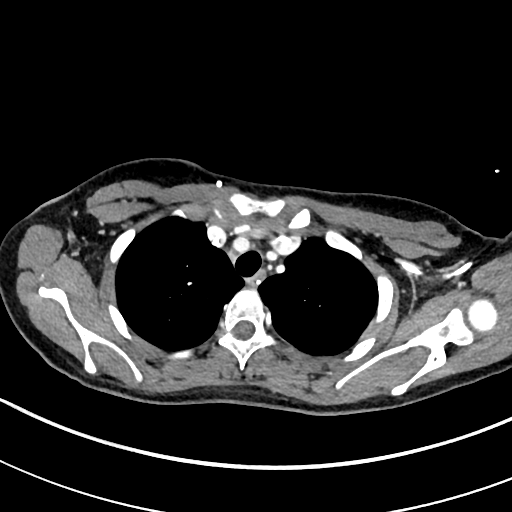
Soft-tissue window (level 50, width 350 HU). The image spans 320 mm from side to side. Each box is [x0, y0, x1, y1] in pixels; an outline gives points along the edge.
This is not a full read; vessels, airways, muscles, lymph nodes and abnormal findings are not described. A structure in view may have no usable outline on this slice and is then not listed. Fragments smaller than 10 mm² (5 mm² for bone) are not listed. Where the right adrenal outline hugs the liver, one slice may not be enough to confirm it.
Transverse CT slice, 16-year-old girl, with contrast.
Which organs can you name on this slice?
Right lung, vertebral canal, esophagus and left lung.
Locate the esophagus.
At [245, 268, 266, 287].
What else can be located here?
- Right lung: outline 173,217 201,223 210,244 225,254 234,270 237,260 243,260 243,272 238,274 243,284 221,308 213,332 200,343 180,349 160,347 138,334 124,318 116,292 116,272 126,249 149,226
- Vertebral canal: [233, 320, 254, 340]
- Left lung: outline 310,238 353,257 377,287 377,304 371,318 357,338 337,353 308,353 285,339 276,330 272,312 258,290 267,278 282,274 286,270 286,259
- Bone: outline 41,287 55,287 62,290 66,295 73,318 82,327 110,342 120,349 133,363 141,375 141,378 139,380 136,378 132,368 126,359 116,350 107,344 96,341 91,341 87,346 87,351 95,367 94,372 88,371 84,366 86,351 84,349 78,332 68,318 63,306 57,300 49,297 42,297 39,294 38,290; outline 111,305 121,315 125,323 127,332 130,336 128,338 122,335 115,326 109,311 109,307; outline 128,230 134,231 132,239 117,259 115,261 112,261 110,258 110,253 114,243 122,234; [176, 352, 187, 357]; outline 243,290 252,290 259,298 264,314 262,324 264,333 276,342 277,348 272,344 257,348 249,355 241,369 235,354 220,344 219,340 228,332 225,327 228,305 233,298 with a hole 240,319 247,319 255,326 255,333 251,338 245,341 237,340 229,333 231,328; [230, 194, 284, 215]; [289, 209, 309, 228]; outline 328,232 334,232 354,245 360,251 361,257 359,258 348,251 330,245 326,239 326,235; outline 455,308 461,312 462,321 471,333 471,342 464,345 459,345 452,341 446,342 443,345 445,362 439,367 416,378 402,393 393,394 392,390 396,386 410,380 424,366 431,353 431,349 428,346 410,346 384,356 353,375 340,387 336,387 336,384 340,380 378,354 407,343 428,328 443,321; outline 370,338 374,339 373,345 361,357 355,360 348,361 345,359 352,353 354,348 360,342; [377, 276, 392, 321]; [469, 301, 496, 330]
- Body surface (skin): outline 140,158 181,158 219,174 267,185 399,196 442,210 482,234 498,237 510,233 510,372 403,407 350,415 307,415 228,402 156,405 106,395 77,383 44,359 22,336 1,306 1,237 45,202 103,170